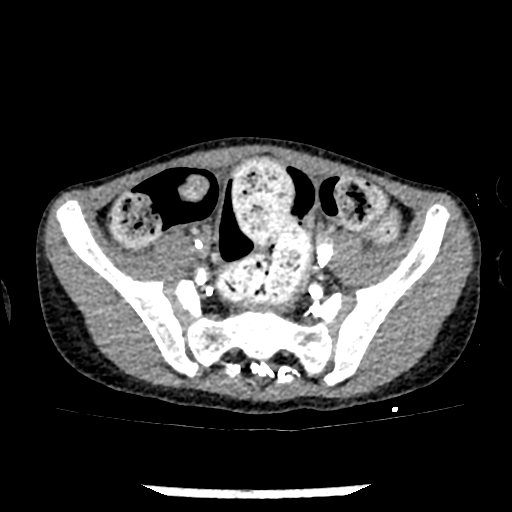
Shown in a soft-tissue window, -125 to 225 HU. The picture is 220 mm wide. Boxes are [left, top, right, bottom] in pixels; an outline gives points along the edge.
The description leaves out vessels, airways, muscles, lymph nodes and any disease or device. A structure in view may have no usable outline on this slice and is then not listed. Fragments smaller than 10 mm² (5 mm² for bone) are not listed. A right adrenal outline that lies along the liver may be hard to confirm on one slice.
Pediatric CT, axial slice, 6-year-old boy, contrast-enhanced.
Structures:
Large intestine: outline 260,156 293,164 315,180 330,174 348,174 375,184 401,215 399,233 388,245 381,246 332,222 316,207 310,233 300,227 274,230 248,255 226,264 219,261 216,252 217,209 206,221 171,229 137,249 125,249 111,236 106,224 110,206 122,192 146,176 170,167 197,166 213,170 223,187 228,174 239,163. Rectum at outline 289,228 305,231 312,242 309,271 295,299 287,306 277,308 232,305 226,302 217,289 218,273 252,255 270,234. Bones: outline 70,200 77,202 94,241 115,268 134,281 162,282 162,293 169,301 172,313 181,327 185,355 198,366 192,376 177,370 165,359 132,306 72,249 57,217 58,209; [175, 280, 200, 317]; outline 246,312 272,313 303,327 323,323 328,330 332,347 323,367 317,372 310,372 293,351 284,348 268,357 258,358 248,355 238,346 225,350 209,365 201,363 189,345 188,328 201,318 221,322; [280, 375, 289, 381]; [322, 293, 341, 323]; outline 436,204 443,206 449,216 433,261 390,308 354,372 329,385 324,378 334,370 339,330 357,304 356,292 378,284 398,268 418,239 427,212. The skin surface is at outline 237,136 277,138 316,146 410,180 437,186 456,196 466,206 481,247 479,305 467,344 440,377 394,399 347,409 248,415 178,405 119,391 82,374 60,354 44,321 36,278 38,229 53,198 76,184 146,164 195,144.